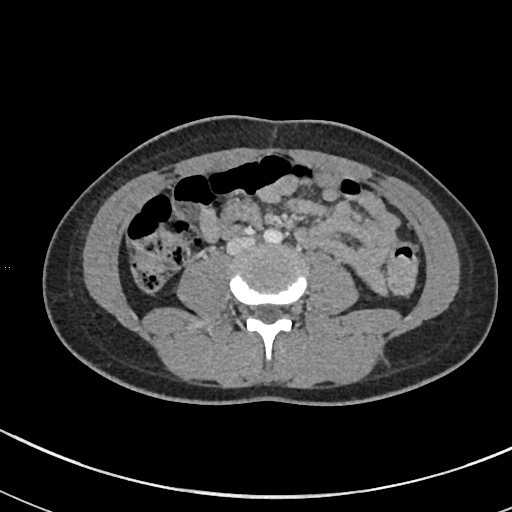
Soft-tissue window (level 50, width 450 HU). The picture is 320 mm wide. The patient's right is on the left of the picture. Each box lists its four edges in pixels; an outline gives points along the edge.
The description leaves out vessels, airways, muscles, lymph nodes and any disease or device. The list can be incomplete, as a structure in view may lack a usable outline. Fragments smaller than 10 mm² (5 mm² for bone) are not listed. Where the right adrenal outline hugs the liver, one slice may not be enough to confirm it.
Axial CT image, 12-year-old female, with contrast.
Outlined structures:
Small intestine: outline (265, 154) (278, 154) (306, 166) (358, 180) (400, 218) (396, 229) (398, 239) (390, 246) (385, 261) (386, 297) (375, 293) (347, 264) (321, 248) (304, 248) (294, 238) (296, 228) (312, 226) (322, 218) (283, 207) (289, 200) (303, 198) (333, 207) (346, 198) (341, 195) (327, 201) (316, 184) (298, 186) (288, 197) (282, 196) (278, 203) (263, 202) (256, 195) (254, 200) (262, 226) (247, 225) (224, 241) (195, 248) (174, 231) (172, 191) (179, 178) (222, 170) with a hole (351, 200) (362, 205) (372, 217) (355, 211) (349, 204) with a hole (342, 232) (357, 238) (360, 246) (353, 248) (340, 241) (338, 236)
Large intestine: outline (160, 192) (165, 192) (172, 198) (171, 229) (186, 244) (189, 259) (165, 284) (152, 294) (146, 295) (132, 279) (124, 230) (132, 214) (148, 198); left=386, top=241, right=419, bottom=297
Skeleton: outline (236, 275) (238, 275) (247, 284) (249, 288) (261, 294) (277, 294) (281, 291) (286, 290) (288, 286) (290, 286) (301, 276) (305, 278) (306, 286) (303, 293) (296, 300) (289, 303) (246, 304) (240, 301) (234, 295) (230, 288) (230, 282) (232, 278); outline (250, 317) (257, 319) (265, 324) (273, 324) (279, 319) (288, 319) (291, 321) (291, 327) (288, 331) (280, 330) (274, 336) (271, 348) (271, 355) (269, 358) (267, 358) (266, 356) (265, 344) (261, 335) (256, 331) (251, 332) (247, 328) (246, 321)
Outer skin contour: outline (224, 115) (271, 120) (327, 120) (346, 124) (391, 144) (437, 179) (477, 223) (495, 262) (495, 314) (476, 351) (449, 373) (420, 387) (348, 405) (302, 405) (279, 401) (203, 405) (169, 401) (115, 383) (73, 354) (50, 323) (42, 290) (44, 261) (58, 224) (94, 181) (142, 143) (181, 124)